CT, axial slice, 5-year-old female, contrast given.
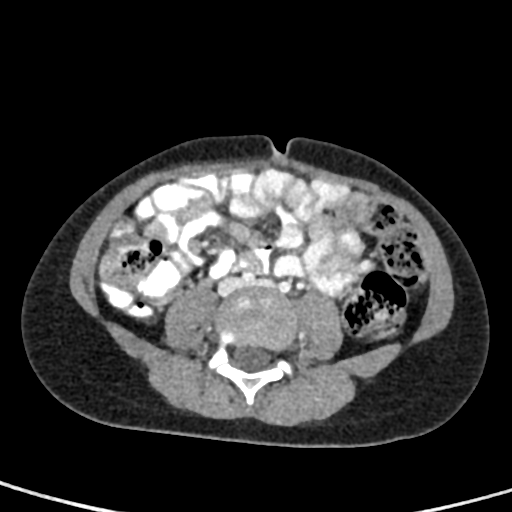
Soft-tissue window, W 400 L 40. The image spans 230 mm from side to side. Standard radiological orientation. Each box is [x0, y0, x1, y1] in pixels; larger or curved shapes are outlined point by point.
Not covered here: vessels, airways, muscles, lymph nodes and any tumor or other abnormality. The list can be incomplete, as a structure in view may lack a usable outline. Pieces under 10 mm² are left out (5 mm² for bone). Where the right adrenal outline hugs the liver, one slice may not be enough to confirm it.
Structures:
Small intestine: outline 266,169 294,174 308,182 318,178 350,189 343,201 345,215 365,244 361,257 374,261 376,265 363,274 343,299 328,297 297,275 233,272 215,279 202,265 182,278 177,295 169,303 156,304 137,289 151,268 147,243 133,214 134,207 145,194 176,178; 46.0 cm²
Large intestine: outline 125,213 134,221 145,243 149,267 135,289 157,309 159,321 155,325 140,323 115,310 105,299 98,283 98,267 108,247 110,230 118,218; outline 354,191 386,200 401,210 417,228 429,266 427,282 413,299 401,328 370,343 351,338 345,332 340,317 342,305 364,277 372,269 384,265 374,251 376,236 362,230 348,215 345,203; 25.1 cm²
Bones: outline 222,347 227,356 227,363 243,372 249,374 270,370 275,368 281,361 285,362 289,366 290,372 288,373 284,371 279,379 265,383 255,392 253,401 249,404 242,390 230,378 219,373 214,367 210,367 209,365 214,355; [222, 333, 233, 344]
Skin surface: outline 228,134 253,134 277,142 312,138 358,151 407,181 453,228 473,262 483,289 489,339 485,364 477,384 462,406 444,423 421,435 379,445 318,448 259,445 99,423 61,403 40,381 24,347 22,303 38,261 63,223 96,190 138,162 187,140